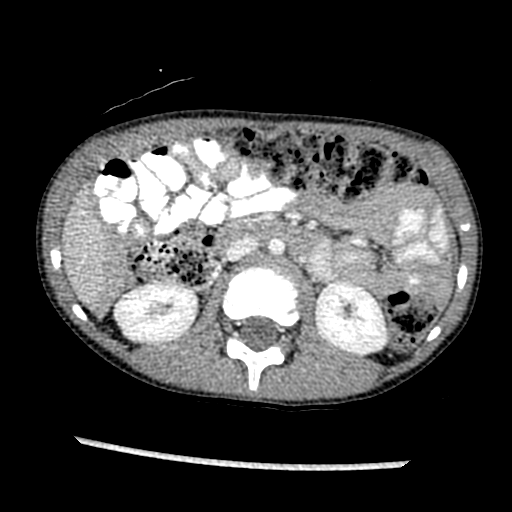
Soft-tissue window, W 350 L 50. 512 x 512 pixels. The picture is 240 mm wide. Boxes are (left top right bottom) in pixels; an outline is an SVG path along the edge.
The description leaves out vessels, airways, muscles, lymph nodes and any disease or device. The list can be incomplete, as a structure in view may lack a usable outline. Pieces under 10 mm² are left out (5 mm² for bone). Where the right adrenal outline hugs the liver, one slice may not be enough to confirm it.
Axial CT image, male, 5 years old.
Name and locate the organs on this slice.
[{"structure": "liver", "location": ["outline M83 187L87 190L91 205L105 234L109 256V280L103 301L98 309L93 310L83 303L71 287L66 276L62 251V231L66 216L76 192Z"], "area": "9.1 cm²"},
{"structure": "small intestine", "location": ["outline M204 134L227 136L238 156L269 164L267 178L274 186L300 195L329 192L341 203L355 205L367 200L384 185L432 187L441 199L453 237L455 274L437 279L416 292L397 289L380 298L359 285L337 280L317 281L309 274L308 261L320 245L325 229L317 220L301 212L233 218L222 224L188 219L163 236H145L131 242L115 238L103 224L93 196L94 178L105 158L133 146Z"], "area": "61.8 cm²"},
{"structure": "right kidney", "location": ["outline M149 282L178 284L192 291L197 310L186 332L166 341L141 343L130 339L119 328L113 314L115 303L130 289Z"], "area": "9.1 cm²"},
{"structure": "large intestine", "location": ["outline M189 220L217 227L216 243L225 255V262L211 286L196 291L185 284L168 280H148L129 285L126 266L130 248L143 238H165Z", "outline M248 125L338 130L389 142L418 156L427 165L431 182H387L356 203H346L329 190L302 193L290 187H280L269 177V160L236 153L230 131Z", "outline M446 278H452L454 281L451 295L439 316L417 345L406 353L390 348L388 346L390 328L381 306L382 300L401 290L418 294L435 282Z"], "area": "39.4 cm²"},
{"structure": "duodenum", "location": ["outline M252 218H263L284 222L315 232L321 238L311 253H307L275 236H246L234 241L226 248L220 247L218 238L219 231L223 226L237 220Z"], "area": "4.4 cm²"},
{"structure": "spinal canal", "location": ["(238 317 278 351)"]},
{"structure": "left kidney", "location": ["outline M337 282L364 289L377 303L387 327V341L382 349L370 353L344 351L321 336L315 324L316 300L326 287Z"], "area": "9.0 cm²"},
{"structure": "bones", "location": ["(50 249 60 268)", "(73 305 85 319)", "outline M256 268L272 270L293 285L299 303V314L292 326L282 325L264 315H249L233 319L226 314L223 304L229 283L238 274Z", "outline M230 339H236L240 341L255 352H262L270 347H278L284 359L279 364H269L264 367L260 372L257 387L254 390L250 389L248 367L245 362L239 358H232L227 353V343Z", "(428 327 439 340)", "(457 265 467 288)", "(461 224 469 230)"]},
{"structure": "skin surface", "location": ["outline M202 108L374 120L415 130L439 142L453 157L467 182L482 233L481 274L475 302L455 339L427 366L385 393L352 403L307 407L166 391L131 377L89 348L57 313L40 278L35 229L44 190L65 157L98 130L139 116Z"]}]